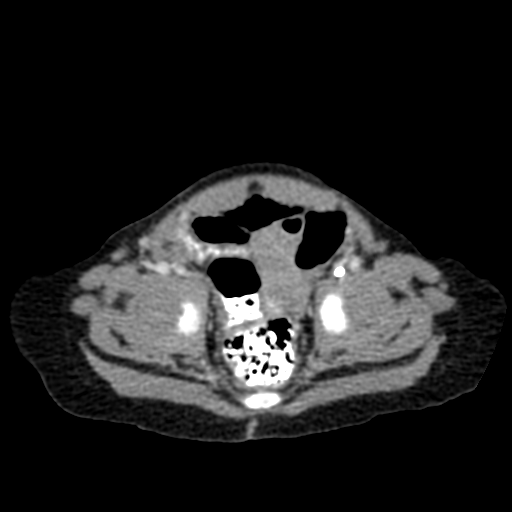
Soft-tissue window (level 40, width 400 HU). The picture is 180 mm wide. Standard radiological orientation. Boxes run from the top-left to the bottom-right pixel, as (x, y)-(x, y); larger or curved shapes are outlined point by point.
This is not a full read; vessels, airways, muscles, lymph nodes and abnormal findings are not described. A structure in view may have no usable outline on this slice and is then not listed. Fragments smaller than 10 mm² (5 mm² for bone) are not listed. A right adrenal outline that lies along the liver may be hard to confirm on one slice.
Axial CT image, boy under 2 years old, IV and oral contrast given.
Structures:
- Small intestine: outline (255, 192) (299, 205) (341, 208) (354, 229) (355, 239) (313, 277) (307, 305) (298, 316) (284, 312) (268, 313) (264, 309) (261, 302) (264, 279) (253, 257) (221, 250) (199, 265) (186, 247) (171, 235) (174, 221) (180, 215) (220, 210); 14.8 cm²
- Large intestine: outline (219, 253) (244, 255) (251, 258) (256, 264) (262, 278) (259, 303) (263, 314) (244, 321) (226, 324) (224, 309) (205, 273) (208, 261); 3.8 cm²
- Rectum: outline (273, 315) (288, 316) (295, 325) (296, 362) (293, 372) (281, 387) (243, 389) (237, 385) (226, 364) (220, 346) (220, 334) (228, 327); 5.9 cm²
- Bones: (178, 303)-(198, 333); (245, 393)-(279, 407); (320, 294)-(346, 332)
- Skin surface: outline (256, 161) (282, 162) (312, 172) (400, 232) (425, 255) (454, 258) (497, 286) (505, 302) (503, 317) (489, 359) (475, 386) (440, 405) (386, 413) (357, 425) (300, 437) (240, 442) (169, 437) (126, 423) (78, 417) (62, 409) (49, 395) (16, 341) (10, 320) (10, 300) (17, 286) (31, 274) (57, 270) (89, 256) (114, 232) (149, 214) (205, 174) (226, 166)